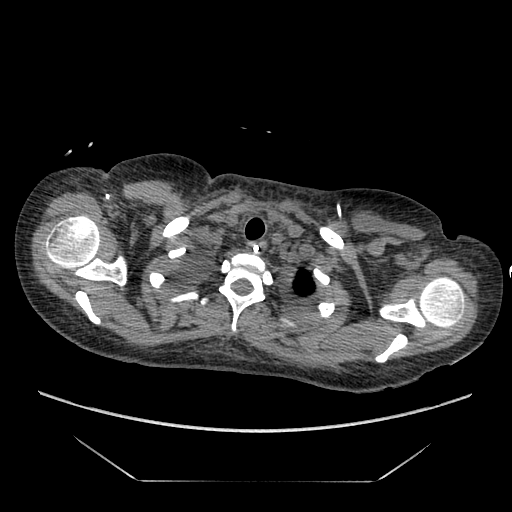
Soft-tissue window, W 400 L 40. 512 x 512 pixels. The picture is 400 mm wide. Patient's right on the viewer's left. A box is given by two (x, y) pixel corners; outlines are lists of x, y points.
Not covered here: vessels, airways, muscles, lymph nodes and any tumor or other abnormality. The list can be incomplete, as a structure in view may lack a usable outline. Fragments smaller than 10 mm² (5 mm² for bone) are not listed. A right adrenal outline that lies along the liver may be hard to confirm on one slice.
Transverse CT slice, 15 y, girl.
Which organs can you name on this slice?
Spinal canal, esophagus and left lung.
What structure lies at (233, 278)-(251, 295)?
Spinal canal.
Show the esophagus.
At (245, 241)-(266, 254).
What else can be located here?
Left lung: (291, 265)-(316, 298)
Skeleton: outline (80, 216) (93, 222) (98, 231) (99, 243) (93, 256) (107, 264) (113, 263) (120, 257) (123, 259) (125, 265) (125, 282) (123, 284) (110, 279) (87, 279) (76, 273) (80, 267) (78, 265) (74, 267) (65, 266) (54, 261) (49, 255) (52, 234) (56, 226); outline (77, 292) (85, 293) (89, 300) (92, 311) (99, 319) (98, 323) (92, 321) (79, 304) (76, 299); (150, 272)-(163, 287); (163, 217)-(187, 237); (168, 248)-(185, 257); (174, 293)-(196, 301); outline (238, 254) (250, 254) (258, 257) (263, 263) (263, 269) (270, 274) (271, 282) (262, 284) (263, 298) (260, 301) (246, 306) (238, 314) (235, 327) (233, 328) (232, 322) (234, 311) (228, 299) (220, 291) (220, 288) (224, 284) (227, 275) (227, 273) (222, 270) (223, 263) (225, 261) (230, 263) with a hole (240, 277) (247, 278) (254, 288) (251, 293) (245, 296) (239, 296) (230, 289) (230, 284); (314, 269)-(329, 284); (319, 302)-(333, 317); (320, 228)-(343, 248); outline (399, 334) (403, 335) (407, 339) (406, 344) (398, 350) (391, 353) (384, 361) (378, 361) (376, 359) (377, 356) (383, 353); outline (440, 278) (451, 280) (463, 293) (465, 312) (460, 319) (450, 325) (437, 325) (426, 319) (424, 325) (420, 327) (406, 321) (395, 321) (381, 315) (380, 311) (385, 306) (403, 304) (409, 300) (413, 301) (416, 309) (421, 313) (420, 297) (424, 289) (431, 282)
Outer skin contour: outline (151, 154) (183, 156) (214, 175) (236, 174) (319, 190) (385, 190) (418, 202) (437, 217) (449, 236) (475, 238) (487, 245) (497, 257) (503, 270) (503, 287) (499, 311) (491, 330) (478, 347) (453, 363) (438, 367) (410, 383) (363, 393) (329, 389) (273, 375) (149, 366) (113, 359) (80, 347) (53, 329) (36, 312) (24, 292) (14, 251) (20, 212) (37, 184) (57, 170) (69, 166) (107, 169)